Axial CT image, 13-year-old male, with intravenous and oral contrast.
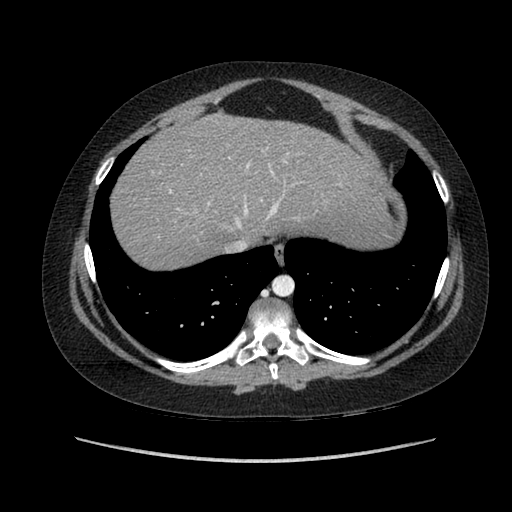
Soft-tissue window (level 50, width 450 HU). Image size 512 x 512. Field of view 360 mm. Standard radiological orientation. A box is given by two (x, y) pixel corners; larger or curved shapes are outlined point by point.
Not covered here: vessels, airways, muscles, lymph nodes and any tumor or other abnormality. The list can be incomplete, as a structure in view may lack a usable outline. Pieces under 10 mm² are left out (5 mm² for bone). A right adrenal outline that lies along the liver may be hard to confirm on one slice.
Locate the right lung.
Outline (132, 145) (136, 145) (136, 149) (115, 179) (107, 196) (107, 207) (115, 240) (136, 266) (148, 272) (175, 272) (219, 256) (240, 254) (262, 246) (273, 249) (277, 273) (250, 303) (233, 338) (206, 357) (174, 359) (145, 345) (120, 324) (98, 284) (90, 247) (94, 201) (116, 159); about 74.1 cm² on this slice.
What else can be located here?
Spinal canal: (262, 333)-(283, 351)
Left lung: outline (409, 151) (429, 172) (445, 211) (445, 256) (433, 290) (419, 318) (392, 342) (367, 353) (335, 351) (313, 339) (300, 324) (294, 310) (296, 282) (286, 269) (284, 249) (291, 240) (300, 239) (321, 240) (359, 254) (384, 252) (398, 246) (408, 230) (410, 214) (404, 194) (395, 185) (394, 178) (403, 168); about 81.9 cm² on this slice
Esophagus: (275, 243)-(283, 265)
Liver: outline (204, 112) (298, 122) (347, 144) (366, 160) (381, 191) (388, 219) (385, 235) (370, 247) (345, 245) (318, 236) (281, 236) (177, 269) (150, 270) (138, 265) (124, 251) (114, 232) (110, 217) (112, 189) (130, 158) (149, 138); about 158.8 cm² on this slice
Skeleton: outline (87, 245) (93, 261) (95, 273) (93, 280) (90, 277) (84, 259) (84, 248); outline (108, 159) (112, 159) (109, 165) (109, 169) (101, 181) (99, 183) (96, 183) (96, 175) (102, 165) (102, 162); outline (242, 332) (245, 333) (245, 339) (238, 344) (233, 355) (208, 368) (188, 373) (177, 372) (167, 368) (160, 362) (160, 360) (166, 360) (169, 362) (176, 363) (189, 363) (208, 358) (228, 348); outline (280, 318) (286, 322) (285, 327) (289, 331) (289, 339) (295, 345) (303, 348) (307, 355) (307, 360) (301, 364) (287, 354) (279, 354) (278, 349) (282, 342) (278, 336) (271, 331) (263, 338) (261, 342) (266, 351) (266, 354) (259, 355) (240, 365) (236, 361) (238, 353) (241, 349) (253, 341) (256, 322) (265, 321) (272, 323); (269, 364)-(277, 378); outline (297, 330) (300, 330) (313, 341) (329, 350) (347, 356) (364, 358) (367, 361) (359, 365) (354, 365) (336, 362) (315, 355) (310, 352) (306, 348) (304, 343) (298, 338) (296, 332); outline (434, 170) (437, 170) (447, 190) (446, 201) (442, 198) (436, 185) (434, 179); outline (446, 259) (448, 261) (448, 269) (441, 289) (435, 296) (435, 289) (438, 276) (442, 265)
Outer skin contour: outline (238, 60) (325, 64) (387, 82) (412, 96) (428, 110) (459, 156) (475, 189) (485, 225) (489, 258) (487, 306) (479, 338) (468, 358) (454, 374) (430, 391) (392, 407) (340, 417) (194, 418) (135, 405) (102, 391) (84, 378) (57, 347) (44, 312) (42, 258) (52, 211) (72, 166) (99, 128) (133, 96) (184, 72)